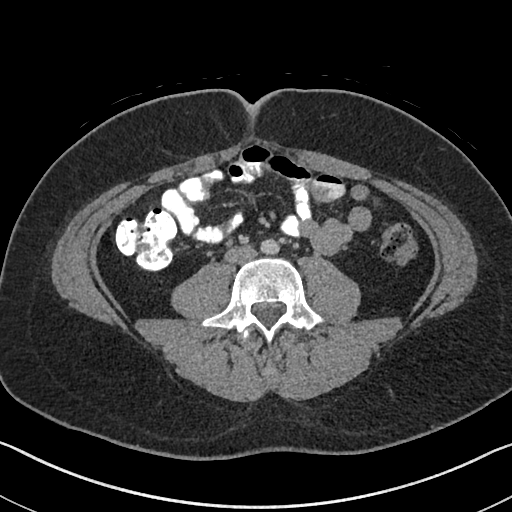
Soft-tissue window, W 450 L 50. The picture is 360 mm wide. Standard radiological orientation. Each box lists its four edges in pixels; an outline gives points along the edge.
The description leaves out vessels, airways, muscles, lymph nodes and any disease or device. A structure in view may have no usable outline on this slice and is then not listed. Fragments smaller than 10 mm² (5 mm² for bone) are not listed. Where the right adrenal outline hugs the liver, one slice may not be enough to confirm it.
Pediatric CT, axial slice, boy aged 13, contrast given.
On this slice:
[{"structure": "large bowel", "location": ["outline (153, 207) (159, 207) (167, 211) (175, 220) (177, 226) (177, 233) (170, 242) (172, 259) (166, 267) (155, 272) (141, 268) (137, 264) (135, 256) (124, 256) (118, 250) (115, 240) (116, 227) (124, 217) (130, 216) (141, 220) (147, 211)", "left=379, top=220, right=419, bottom=266"]},
{"structure": "small bowel", "location": ["outline (212, 169) (221, 170) (225, 174) (225, 179) (217, 181) (211, 186) (211, 199) (198, 203) (194, 207) (201, 219) (200, 225) (208, 226) (221, 222) (237, 210) (243, 210) (246, 214) (244, 223) (220, 245) (203, 243) (181, 234) (174, 216) (161, 205) (161, 196) (165, 190) (174, 188) (181, 180) (199, 176)", "outline (254, 143) (274, 154) (286, 156) (309, 169) (313, 176) (327, 172) (342, 179) (347, 189) (342, 198) (327, 203) (313, 198) (309, 200) (311, 216) (315, 221) (322, 222) (332, 217) (344, 223) (348, 212) (354, 206) (361, 205) (371, 210) (370, 227) (366, 231) (355, 232) (352, 240) (343, 243) (339, 251) (330, 257) (314, 250) (307, 237) (295, 238) (282, 233) (282, 219) (296, 213) (291, 182) (267, 170) (252, 185) (235, 186) (226, 171) (226, 166) (238, 159) (239, 152)", "outline (357, 183) (361, 183) (368, 186) (372, 192) (386, 200) (386, 205) (381, 212) (375, 212) (372, 203) (367, 201) (356, 201) (350, 196) (350, 189)"]},
{"structure": "bone", "location": ["outline (261, 259) (283, 260) (295, 269) (301, 280) (306, 303) (321, 320) (308, 329) (305, 326) (296, 327) (287, 321) (283, 322) (274, 330) (270, 340) (253, 322) (244, 328) (247, 330) (245, 337) (243, 331) (238, 331) (235, 325) (229, 328) (204, 325) (203, 322) (207, 318) (220, 314) (230, 303) (234, 281) (241, 268) with a hole (276, 300) (286, 304) (286, 312) (268, 331) (250, 312) (250, 306) (254, 302)"]},
{"structure": "body surface (skin)", "location": ["outline (205, 88) (226, 88) (251, 100) (285, 88) (350, 90) (401, 108) (453, 142) (510, 209) (511, 392) (444, 429) (379, 451) (355, 455) (270, 451) (228, 459) (188, 461) (130, 451) (67, 429) (24, 407) (4, 389) (0, 382) (1, 260) (14, 225) (40, 179) (55, 160) (86, 132) (118, 112) (160, 96)"]}]